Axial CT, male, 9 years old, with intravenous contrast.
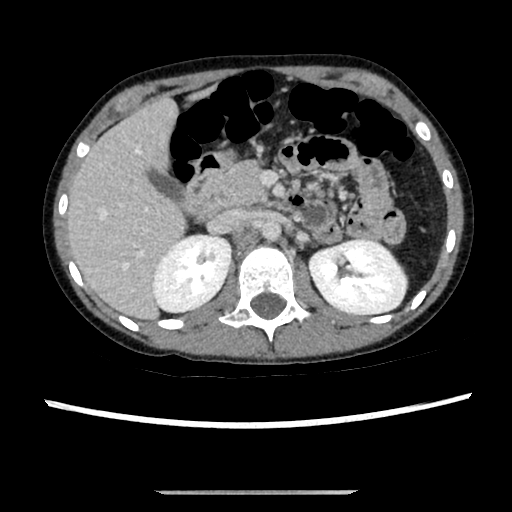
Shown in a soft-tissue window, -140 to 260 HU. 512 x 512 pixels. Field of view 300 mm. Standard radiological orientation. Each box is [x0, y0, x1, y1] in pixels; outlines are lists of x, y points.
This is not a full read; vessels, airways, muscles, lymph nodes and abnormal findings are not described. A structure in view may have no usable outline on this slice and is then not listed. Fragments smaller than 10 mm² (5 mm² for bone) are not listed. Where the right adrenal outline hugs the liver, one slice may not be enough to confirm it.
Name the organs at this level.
Spinal canal, liver, gallbladder, pancreas, duodenum, small intestine, large intestine, right kidney and left kidney.
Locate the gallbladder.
Outline 148,168 160,170 176,180 185,189 188,195 187,205 185,207 180,207 158,192 151,185 146,177 145,171.
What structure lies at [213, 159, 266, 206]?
Pancreas.
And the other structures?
Spinal canal: [250, 291, 285, 319]
Liver: outline 169,97 178,108 168,139 170,169 148,166 143,169 143,175 160,196 180,211 186,229 159,257 151,275 150,293 158,315 153,319 140,319 109,306 84,279 68,240 68,201 74,177 98,139 130,115; [188, 84, 215, 99]
Duodenum: outline 230,148 235,150 237,159 221,174 213,186 211,194 214,203 198,213 191,215 188,209 190,195 187,188 197,172 198,162 206,152 227,150
Small intestine: outline 314,133 347,138 353,142 360,156 382,162 395,205 403,212 407,224 405,236 399,243 345,235 333,243 319,244 302,225 282,211 280,204 290,190 313,200 328,199 337,205 336,222 342,230 347,212 359,196 354,177 348,170 314,169 291,175 282,166 277,155 279,143 290,136
Large intestine: outline 250,69 265,69 273,77 274,91 269,98 274,109 272,124 237,144 228,142 220,135 204,147 192,178 183,183 173,173 170,153 170,139 181,111 211,94 223,78; outline 300,81 323,87 341,86 361,96 375,98 404,121 415,144 413,154 404,162 389,152 381,157 362,154 353,134 358,120 351,113 348,116 348,127 340,134 320,132 311,123 294,118 286,107 286,96 289,89
Right kidney: outline 193,234 219,236 227,240 231,247 228,272 219,290 205,303 189,311 170,313 163,310 154,298 153,277 165,253 176,242
Left kidney: outline 353,239 367,239 381,244 403,270 407,288 402,301 395,308 374,314 347,313 332,306 319,291 308,267 309,258 319,250
Bones: [58, 194, 68, 214]; [69, 262, 82, 285]; [77, 142, 89, 157]; [119, 316, 138, 330]; [158, 319, 183, 329]; outline 261,247 275,249 284,255 292,270 293,296 298,305 308,313 301,320 294,317 277,326 271,340 261,327 248,324 235,327 219,319 235,310 240,299 240,266 252,251 with a hole 261,291 278,293 287,301 282,312 273,319 261,318 250,307 250,300; [370, 315, 391, 323]; [411, 290, 425, 309]; [416, 122, 430, 140]; [442, 170, 453, 187]; [446, 230, 455, 251]
Skin surface: outline 272,54 344,54 374,62 402,80 439,122 463,163 473,200 471,248 455,289 442,307 405,339 379,351 338,361 287,366 234,365 146,355 120,345 99,331 74,307 59,286 48,261 42,212 48,180 60,151 91,107 113,86 134,74 196,58